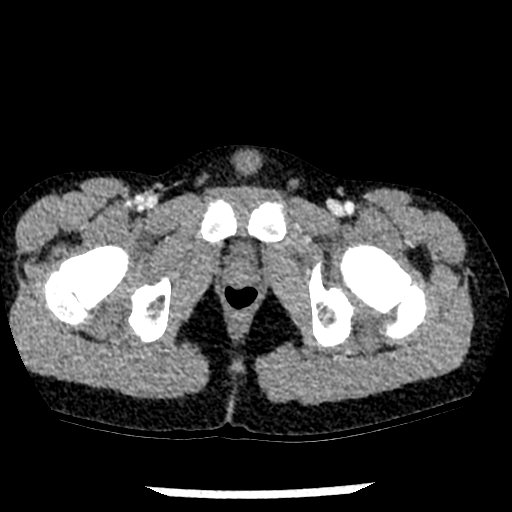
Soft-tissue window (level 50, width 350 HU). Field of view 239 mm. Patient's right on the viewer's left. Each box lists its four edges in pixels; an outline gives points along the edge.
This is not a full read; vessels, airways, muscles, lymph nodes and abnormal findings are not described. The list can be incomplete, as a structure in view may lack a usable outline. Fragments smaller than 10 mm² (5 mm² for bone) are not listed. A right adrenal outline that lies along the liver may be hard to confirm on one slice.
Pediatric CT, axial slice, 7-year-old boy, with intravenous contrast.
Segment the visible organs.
[{"structure": "right proximal femur", "location": ["outline (100, 247) (116, 247) (125, 252) (128, 256) (127, 269) (118, 283) (90, 309) (82, 323) (72, 324) (64, 321) (48, 304) (46, 283) (63, 262)"]},
{"structure": "rectum", "location": ["left=222, top=284, right=259, bottom=314"]},
{"structure": "prostate", "location": ["left=224, top=244, right=257, bottom=284"]},
{"structure": "left proximal femur", "location": ["outline (357, 244) (368, 244) (384, 252) (423, 294) (423, 319) (398, 338) (387, 336) (380, 329) (382, 324) (396, 320) (396, 309) (386, 312) (372, 307) (356, 295) (346, 282) (343, 261) (349, 250)"]},
{"structure": "other bones", "location": ["left=128, top=278, right=170, bottom=342", "left=201, top=200, right=236, bottom=242", "left=247, top=202, right=286, bottom=241", "left=309, top=264, right=353, bottom=346"]},
{"structure": "skin surface", "location": ["outline (227, 145) (274, 148) (343, 178) (428, 190) (452, 202) (470, 218) (493, 253) (510, 294) (491, 353) (468, 393) (451, 403) (383, 423) (301, 436) (265, 435) (232, 428) (189, 432) (140, 431) (79, 419) (58, 411) (46, 400) (24, 363) (1, 302) (1, 215) (28, 189) (52, 176) (92, 170) (159, 172) (205, 150)"]}]